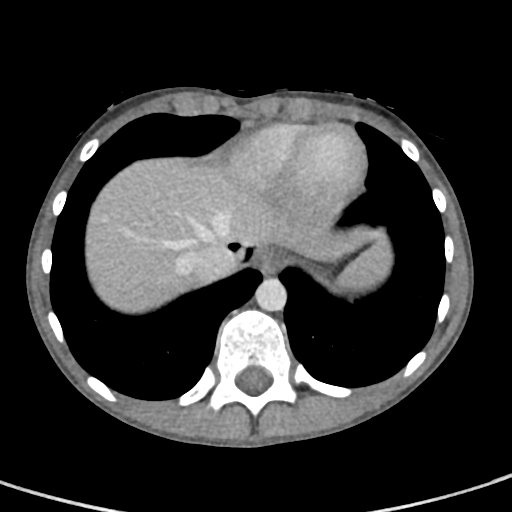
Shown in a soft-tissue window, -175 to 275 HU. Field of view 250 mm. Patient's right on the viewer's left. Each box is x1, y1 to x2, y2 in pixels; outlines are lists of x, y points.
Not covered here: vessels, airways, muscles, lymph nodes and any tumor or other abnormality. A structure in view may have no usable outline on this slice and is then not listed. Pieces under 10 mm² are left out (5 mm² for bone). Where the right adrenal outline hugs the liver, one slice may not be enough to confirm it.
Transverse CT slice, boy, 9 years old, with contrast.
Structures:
| Label | Position |
|---|---|
| Vertebral canal | x1=236 y1=366 x2=272 y2=395 |
| Right lung | outline [151, 114, 171, 114, 182, 118, 226, 116, 238, 127, 218, 145, 198, 155, 134, 159, 99, 188, 89, 205, 83, 227, 83, 269, 93, 295, 108, 310, 138, 318, 159, 312, 179, 298, 243, 270, 256, 270, 261, 276, 251, 296, 228, 311, 220, 321, 211, 358, 201, 376, 186, 391, 168, 399, 142, 399, 127, 395, 87, 371, 70, 350, 50, 297, 52, 241, 58, 217, 74, 181, 98, 149, 121, 128]; area 55.0 cm² |
| Left lung | outline [358, 123, 374, 128, 394, 142, 422, 173, 441, 219, 445, 270, 433, 328, 425, 344, 392, 375, 374, 383, 346, 387, 317, 379, 296, 358, 284, 320, 288, 288, 280, 275, 288, 268, 296, 268, 331, 297, 352, 306, 375, 296, 390, 281, 396, 265, 396, 247, 388, 226, 369, 221, 342, 222, 355, 203, 369, 191, 366, 179, 370, 161, 366, 144, 356, 128]; area 50.4 cm² |
| Heart | outline [334, 122, 348, 125, 358, 136, 365, 150, 366, 167, 361, 186, 340, 208, 331, 224, 316, 226, 298, 221, 231, 180, 228, 174, 230, 153, 237, 144, 261, 128, 273, 124, 320, 125]; area 25.6 cm² |
| Esophagus | x1=254 y1=249 x2=277 y2=273; area 1.1 cm² |
| Liver | outline [156, 158, 219, 164, 238, 189, 311, 228, 342, 232, 365, 226, 371, 229, 381, 227, 384, 231, 332, 262, 267, 243, 255, 251, 248, 265, 241, 267, 226, 248, 204, 248, 195, 263, 197, 285, 152, 307, 125, 311, 107, 303, 90, 279, 86, 259, 90, 215, 101, 193, 121, 172, 136, 162]; area 54.0 cm² |
| Spleen | outline [384, 235, 387, 238, 391, 250, 391, 266, 386, 277, 380, 283, 366, 291, 350, 290, 337, 286, 335, 281, 346, 267]; area 4.4 cm² |
| Bone | x1=41 y1=250 x2=51 y2=272; x1=48 y1=312 x2=62 y2=341; x1=53 y1=192 x2=65 y2=214; x1=80 y1=140 x2=97 y2=160; x1=87 y1=377 x2=115 y2=400; outline [207, 368, 209, 368, 213, 374, 213, 385, 207, 390, 202, 397, 196, 401, 189, 403, 187, 405, 182, 405, 180, 403, 180, 398, 197, 384]; outline [249, 310, 270, 317, 280, 329, 289, 359, 288, 383, 295, 398, 293, 401, 270, 400, 255, 414, 240, 401, 227, 402, 215, 409, 210, 403, 221, 380, 217, 363, 224, 326, 235, 316] with a hole [252, 362, 264, 366, 274, 378, 273, 384, 256, 397, 246, 395, 234, 384, 235, 375]; outline [299, 365, 301, 365, 304, 370, 315, 380, 332, 386, 345, 388, 350, 392, 346, 396, 336, 397, 328, 395, 313, 388, 305, 381, 297, 382, 294, 376]; x1=402 y1=140 x2=418 y2=160; x1=404 y1=352 x2=425 y2=375; x1=433 y1=189 x2=446 y2=211; x1=438 y1=295 x2=449 y2=321; x1=445 y1=237 x2=453 y2=261 |
| Body surface (skin) | outline [172, 87, 209, 88, 240, 96, 275, 90, 344, 92, 385, 106, 423, 142, 449, 183, 461, 210, 471, 250, 473, 288, 466, 321, 454, 345, 439, 365, 397, 403, 349, 428, 310, 439, 260, 447, 198, 445, 163, 438, 114, 417, 86, 397, 54, 360, 36, 326, 26, 283, 30, 239, 43, 202, 80, 136, 105, 111, 133, 96] |